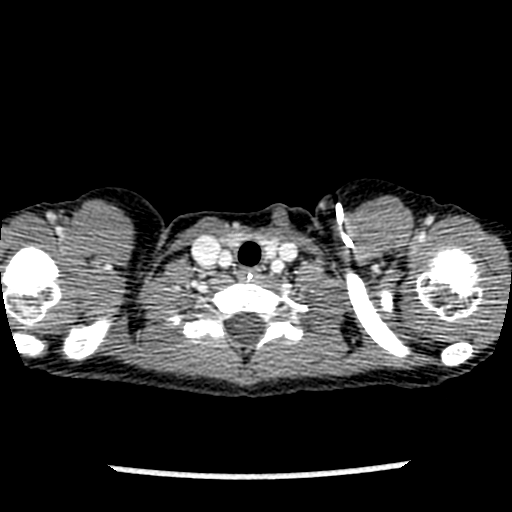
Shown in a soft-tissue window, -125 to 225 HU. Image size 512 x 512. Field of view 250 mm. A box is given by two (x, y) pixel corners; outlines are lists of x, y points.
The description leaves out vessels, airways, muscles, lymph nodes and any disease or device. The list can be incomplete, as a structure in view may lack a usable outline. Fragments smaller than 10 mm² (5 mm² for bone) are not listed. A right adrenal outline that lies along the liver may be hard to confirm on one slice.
Axial CT image, male aged 6, IV and oral contrast given.
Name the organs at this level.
Spinal canal and esophagus.
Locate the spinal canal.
At (224, 311)-(267, 344).
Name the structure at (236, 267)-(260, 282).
Esophagus.
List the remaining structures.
- Bones: outline (27, 247) (44, 252) (53, 261) (58, 275) (52, 281) (60, 289) (61, 295) (58, 301) (49, 307) (44, 317) (32, 325) (15, 319) (10, 314) (4, 299) (4, 293) (8, 287) (3, 281) (5, 269) (10, 260) (21, 249); (15, 333)-(43, 355); (64, 321)-(107, 358); outline (240, 283) (255, 284) (280, 297) (286, 296) (295, 303) (306, 306) (306, 311) (295, 312) (299, 316) (299, 322) (294, 327) (301, 330) (300, 338) (298, 340) (290, 339) (283, 333) (279, 337) (259, 345) (271, 323) (288, 321) (291, 318) (291, 312) (294, 309) (283, 300) (274, 306) (276, 315) (267, 320) (262, 313) (241, 309) (232, 313) (229, 316) (229, 321) (219, 322) (224, 332) (222, 335) (214, 337) (206, 332) (199, 337) (187, 337) (183, 332) (183, 327) (187, 322) (192, 323) (201, 319) (217, 320) (225, 314) (213, 300) (214, 295) (228, 286); outline (350, 274) (361, 280) (364, 284) (368, 299) (379, 318) (406, 348) (406, 353) (402, 356) (390, 353) (380, 346) (361, 324) (348, 293) (348, 277); (381, 291)-(392, 310); outline (454, 249) (458, 249) (461, 256) (467, 255) (472, 260) (470, 263) (477, 268) (478, 279) (475, 286) (481, 289) (483, 297) (481, 302) (477, 304) (477, 309) (470, 314) (449, 321) (442, 319) (434, 310) (422, 303) (416, 290) (416, 281) (420, 275) (430, 272) (435, 267) (433, 262) (439, 253) (450, 252); (442, 342)-(472, 365)
- Skin surface: outline (362, 178) (392, 182) (510, 228) (510, 303) (491, 351) (466, 373) (426, 388) (378, 386) (259, 398) (219, 397) (61, 377) (35, 369) (20, 354) (1, 304) (0, 229) (3, 216) (27, 206) (66, 200) (104, 187) (130, 190) (168, 216) (196, 211) (250, 211) (277, 204) (309, 206) (344, 184)